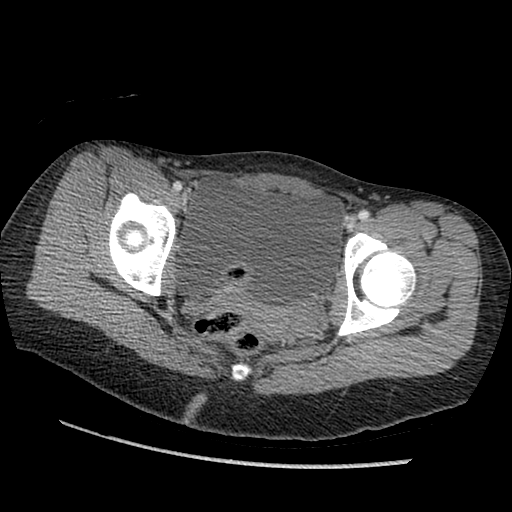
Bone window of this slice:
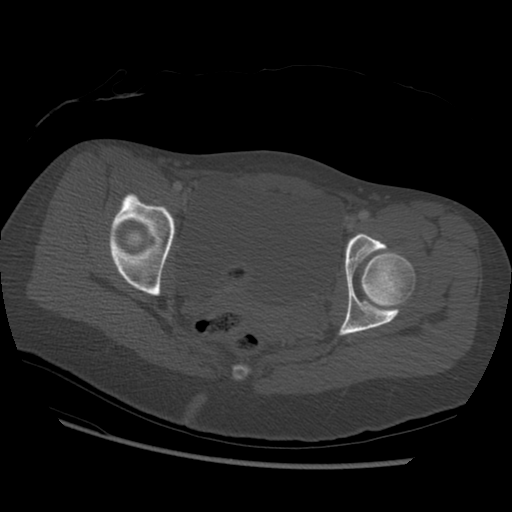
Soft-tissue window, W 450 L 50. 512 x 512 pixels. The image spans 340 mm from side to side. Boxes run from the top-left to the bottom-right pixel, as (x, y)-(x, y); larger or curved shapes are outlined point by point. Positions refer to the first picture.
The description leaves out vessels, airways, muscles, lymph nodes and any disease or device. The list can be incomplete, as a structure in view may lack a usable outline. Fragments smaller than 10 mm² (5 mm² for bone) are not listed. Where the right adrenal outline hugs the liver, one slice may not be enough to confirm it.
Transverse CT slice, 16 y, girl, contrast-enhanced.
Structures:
Right femoral head at outline (130, 229) (137, 230) (142, 235) (141, 245) (136, 248) (129, 247) (124, 240) (125, 232). The urinary bladder is at outline (209, 175) (260, 192) (302, 198) (319, 195) (339, 198) (343, 203) (341, 247) (331, 285) (325, 290) (310, 292) (293, 303) (269, 303) (250, 295) (251, 269) (242, 261) (234, 261) (222, 269) (212, 290) (201, 294) (181, 293) (176, 279) (176, 262) (182, 231) (194, 188) (201, 178). The rectum is at outline (222, 309) (231, 309) (240, 314) (243, 319) (244, 327) (263, 342) (264, 345) (258, 353) (251, 356) (238, 356) (221, 341) (203, 339) (192, 333) (191, 326) (196, 319). Uterus and cervix: outline (233, 263) (242, 264) (249, 268) (250, 279) (246, 293) (250, 298) (263, 304) (294, 308) (291, 327) (282, 340) (271, 342) (261, 338) (246, 324) (244, 316) (236, 309) (228, 306) (212, 307) (211, 297) (218, 287) (222, 272). Left femoral head: outline (385, 253) (393, 253) (404, 257) (411, 264) (415, 272) (415, 286) (409, 296) (403, 302) (389, 306) (378, 305) (372, 301) (365, 293) (361, 284) (363, 271) (369, 261) (374, 256). The other bones are at outline (129, 193) (135, 194) (145, 204) (164, 206) (174, 219) (175, 233) (162, 268) (158, 295) (148, 294) (129, 284) (117, 271) (109, 252) (112, 220) (122, 199) with a hole (130, 228) (139, 230) (143, 235) (142, 245) (136, 249) (129, 248) (123, 240) (124, 232); (233, 365)-(248, 378); outline (357, 233) (364, 233) (378, 239) (387, 247) (384, 253) (374, 255) (365, 265) (360, 278) (364, 293) (376, 305) (393, 306) (399, 311) (386, 324) (353, 334) (339, 335) (347, 310) (348, 297) (344, 269) (345, 248) (349, 239). The skin surface is at outline (92, 140) (121, 140) (178, 154) (283, 152) (314, 160) (366, 182) (440, 196) (472, 211) (496, 235) (510, 258) (511, 266) (510, 296) (495, 344) (475, 386) (463, 402) (451, 409) (387, 429) (328, 441) (242, 439) (197, 431) (139, 411) (23, 349) (14, 337) (1, 296) (1, 228) (35, 180) (60, 155).